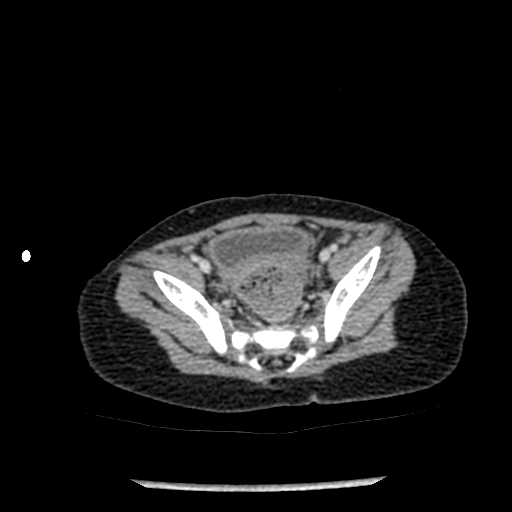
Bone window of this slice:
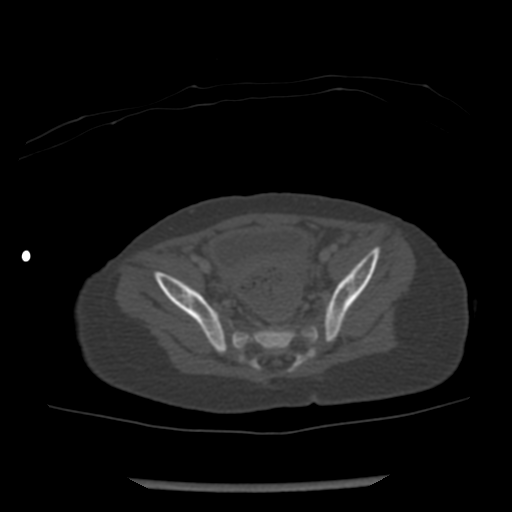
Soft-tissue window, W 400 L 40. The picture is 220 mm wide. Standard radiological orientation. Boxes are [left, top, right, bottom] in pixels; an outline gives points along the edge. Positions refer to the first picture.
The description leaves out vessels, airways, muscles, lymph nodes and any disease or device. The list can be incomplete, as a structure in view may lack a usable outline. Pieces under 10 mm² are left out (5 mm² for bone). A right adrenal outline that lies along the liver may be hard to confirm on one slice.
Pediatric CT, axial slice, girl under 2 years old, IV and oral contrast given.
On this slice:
Large bowel: outline 309,232 315,238 315,245 312,253 312,258 309,262 301,264 288,264 282,263 277,260 280,258 287,258 302,254 308,247
Bladder: outline 288,225 297,226 307,234 305,249 299,253 287,256 259,256 243,261 232,269 223,270 216,264 208,249 208,241 213,236 228,230 248,226; area 5.7 cm²
Rectum: outline 259,261 283,264 295,270 300,277 302,292 299,303 292,315 285,320 275,321 259,315 242,302 232,289 237,275 247,266; area 5.9 cm²
Uterus with cervix: outline 267,257 273,258 275,260 259,259 245,265 239,270 229,285 225,283 221,277 223,272 231,271 245,262 257,258
Bone: outline 156,271 177,278 199,292 208,304 218,313 224,333 225,351 217,351 208,341 197,322 168,299 154,277 154,272; [232, 329, 294, 349]; [250, 359, 259, 369]; outline 311,348 315,350 314,355 308,357 292,371 288,371 296,360 296,355 300,354 303,356; [302, 326, 317, 341]; outline 376,246 379,247 379,257 372,277 346,312 337,335 331,341 326,341 324,317 326,306 331,295 342,278
Body surface (skin): outline 267,193 307,194 362,204 399,218 424,233 457,269 465,289 465,340 459,360 449,375 431,387 394,397 240,413 207,412 163,403 116,387 101,378 86,360 76,329 77,302 89,279 150,227 184,208 216,198